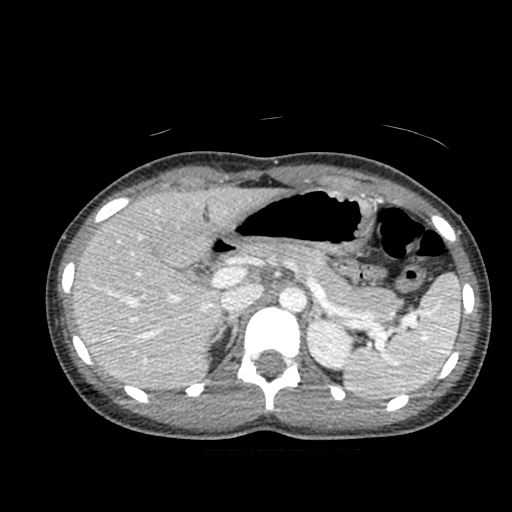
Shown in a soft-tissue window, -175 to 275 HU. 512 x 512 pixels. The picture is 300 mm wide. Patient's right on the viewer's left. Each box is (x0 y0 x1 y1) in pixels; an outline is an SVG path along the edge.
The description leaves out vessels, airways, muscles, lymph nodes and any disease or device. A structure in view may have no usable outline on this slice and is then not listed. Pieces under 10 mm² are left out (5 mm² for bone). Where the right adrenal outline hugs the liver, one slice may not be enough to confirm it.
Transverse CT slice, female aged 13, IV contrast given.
Anatomy:
| Label | Position |
|---|---|
| Spinal canal | (258 349 284 376) |
| Liver | outline M210 189L289 191L249 209L211 239L203 258L178 271L190 282L220 293L218 299L223 316L207 345L205 357L208 368L204 377L173 390H149L119 380L93 357L78 327L73 287L81 258L100 228L133 204L157 194Z; (240 270 262 285) |
| Spleen | outline M446 272L455 274L459 282L460 317L451 350L437 373L421 387L395 397L366 398L349 391L344 384L343 371L353 352L361 346L378 352L395 334L412 330L424 313L422 301L426 292Z |
| Stomach | outline M313 186L355 194L373 205L374 219L369 237L356 253L330 257L304 243L283 240L240 242L221 234L254 207L293 190Z |
| Pancreas | outline M270 241L311 247L317 250L324 257L325 262L350 284L385 288L396 295L403 305L390 309L388 318L382 320L373 308L347 307L332 302L327 296L324 284L319 279H302L299 264L283 255L275 253L267 257L251 254L237 255L242 249V244Z |
| Duodenum | (208 236 240 261) |
| Small intestine | (328 257 388 285) |
| Large intestine | outline M382 203L395 204L408 210L433 228L447 246L446 256L428 263L422 284L410 293L402 294L394 287L397 276L403 270L401 262L377 253L368 245L374 228L377 206Z |
| Right adrenal gland | outline M232 314L238 315L237 332L232 344L225 352V347L230 338L233 328L231 325H228L225 328L221 340L214 343H211L210 341L226 323L227 317Z |
| Left adrenal gland | (308 298 321 318) |
| Left kidney | (306 319 353 370) |
| Bones | (62 262 74 292); (73 336 92 364); outline M119 198H125L128 201L122 208L105 219L101 221L95 220V217L101 208L112 200Z; (124 385 147 402); (186 383 203 396); outline M268 307L285 310L296 319L299 330V347L298 352L290 359L297 365L300 378L295 386H286L276 392L273 408L270 410L266 409L263 390L257 384L245 382L237 375L245 352V331L248 322L254 314Z with a hole M265 349L280 352L288 365L280 377L269 383L256 372V367L251 361Z; (330 386 345 400); (386 395 408 411); outline M433 216H438L448 223L453 230L455 236L454 240H449L440 233L432 221Z; (438 352 458 378); (462 284 474 313) |
| Skin surface | outline M196 150L238 152L258 157L296 152L356 154L404 172L445 201L459 214L473 235L485 264L491 291L489 344L467 396L447 416L428 427L406 433L353 438H297L267 428L227 438H179L122 427L91 409L66 378L48 332L46 275L54 247L84 205L111 182L151 160Z |